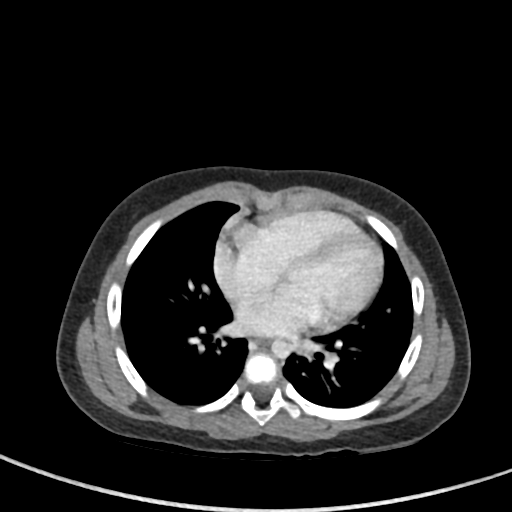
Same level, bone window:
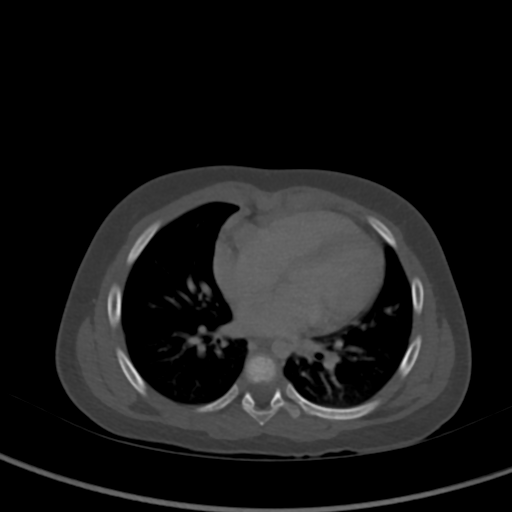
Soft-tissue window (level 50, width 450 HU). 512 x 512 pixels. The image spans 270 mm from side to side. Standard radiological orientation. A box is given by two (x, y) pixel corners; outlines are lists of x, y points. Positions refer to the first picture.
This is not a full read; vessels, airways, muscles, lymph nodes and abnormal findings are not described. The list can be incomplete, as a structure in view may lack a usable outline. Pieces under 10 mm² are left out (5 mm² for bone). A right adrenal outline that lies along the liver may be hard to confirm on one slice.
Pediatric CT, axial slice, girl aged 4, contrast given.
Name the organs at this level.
Right lung, heart, thymus, vertebral canal, esophagus and left lung.
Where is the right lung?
Outline (209, 202) (224, 202) (237, 208) (219, 228) (211, 260) (213, 279) (231, 311) (231, 318) (212, 331) (202, 324) (193, 335) (181, 333) (185, 339) (181, 349) (193, 346) (201, 357) (211, 345) (220, 358) (222, 349) (230, 340) (244, 340) (247, 350) (239, 374) (222, 395) (206, 403) (181, 403) (157, 391) (134, 366) (122, 328) (122, 297) (134, 263) (156, 233) (183, 214) with a hole (188, 277) (196, 285) (193, 294) (185, 283) with a hole (201, 281) (212, 289) (209, 300) (204, 295) (201, 300) (197, 298).
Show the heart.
Outline (308, 209) (337, 212) (376, 241) (383, 261) (375, 292) (350, 322) (332, 331) (301, 338) (243, 332) (216, 278) (216, 249) (250, 218).
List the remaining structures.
- Thymus: outline (235, 215) (242, 215) (244, 216) (244, 218) (219, 242) (216, 247) (223, 226) (230, 218)
- Vertebral canal: (253, 385)-(271, 401)
- Esophagus: (255, 337)-(270, 346)
- Left lung: outline (384, 245) (390, 246) (397, 255) (411, 290) (411, 333) (399, 365) (389, 380) (361, 403) (335, 407) (310, 401) (284, 375) (286, 360) (294, 355) (311, 362) (319, 353) (323, 367) (331, 373) (334, 370) (341, 358) (342, 340) (336, 339) (328, 348) (317, 338) (356, 324) (372, 304) (384, 278)
- Bone: (107, 284)-(120, 327); outline (117, 348) (119, 348) (125, 354) (143, 381) (145, 386) (145, 395) (140, 393) (128, 381) (122, 371) (116, 354); outline (157, 221) (160, 222) (159, 225) (150, 234) (140, 252) (129, 264) (127, 262) (127, 257) (132, 246) (139, 236) (148, 227); outline (234, 385) (236, 385) (238, 388) (237, 393) (223, 407) (211, 411) (197, 411) (198, 408) (211, 404) (223, 397); outline (278, 388) (282, 399) (292, 409) (297, 409) (299, 411) (299, 414) (296, 417) (293, 417) (285, 407) (281, 406) (261, 425) (242, 407) (242, 400) (245, 394) (248, 392) (254, 401) (254, 409) (257, 411) (267, 411) (271, 408) (270, 402) (276, 389); (246, 354)-(275, 382); outline (288, 384) (290, 384) (295, 391) (307, 401) (326, 408) (348, 409) (361, 406) (375, 400) (378, 400) (379, 402) (372, 410) (359, 417) (345, 420) (331, 420) (307, 413) (294, 399) (286, 393) (286, 386); (368, 216)-(396, 247); outline (418, 335) (421, 337) (421, 344) (417, 358) (408, 373) (402, 377) (399, 372) (400, 365) (408, 348); (412, 277)-(424, 313)
- Body surface (skin): outline (212, 166) (308, 169) (348, 174) (392, 191) (422, 216) (445, 257) (469, 337) (467, 387) (460, 404) (445, 422) (415, 443) (384, 451) (337, 452) (313, 457) (228, 454) (195, 451) (117, 435) (100, 426) (74, 403) (58, 373) (56, 345) (72, 284) (94, 236) (114, 208) (147, 182) (174, 172)